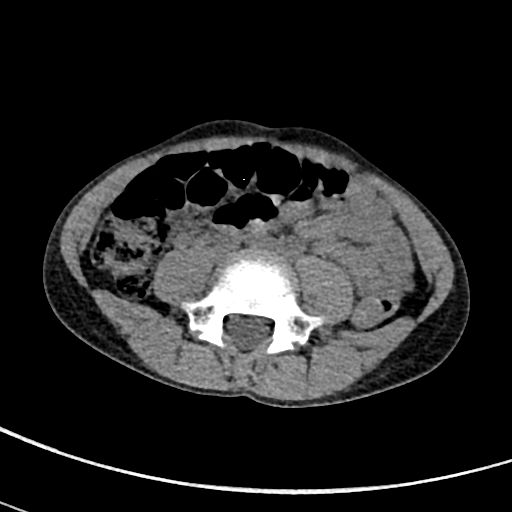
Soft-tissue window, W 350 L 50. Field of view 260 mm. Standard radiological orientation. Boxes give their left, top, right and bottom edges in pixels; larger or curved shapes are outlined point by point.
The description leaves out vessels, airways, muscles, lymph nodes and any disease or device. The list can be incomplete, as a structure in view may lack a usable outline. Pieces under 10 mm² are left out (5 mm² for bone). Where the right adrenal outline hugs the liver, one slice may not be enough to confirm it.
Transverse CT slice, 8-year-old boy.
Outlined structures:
[{"structure": "large bowel", "location": ["outline (106, 215) (113, 219) (117, 232) (125, 238) (148, 244) (165, 243) (169, 246) (169, 250) (153, 272) (151, 292) (144, 300) (133, 301) (121, 296) (115, 288) (114, 279) (105, 270) (93, 268) (88, 261) (92, 238) (100, 220)", "left=350, top=291, right=403, bottom=330"]},
{"structure": "small bowel", "location": ["outline (255, 140) (274, 142) (303, 157) (367, 178) (385, 198) (407, 238) (413, 259) (414, 290) (382, 290) (357, 297) (354, 282) (343, 266) (310, 254) (306, 244) (291, 233) (269, 233) (227, 253) (214, 255) (197, 246) (173, 248) (167, 242) (133, 239) (121, 234) (115, 218) (106, 212) (121, 188) (164, 154) (228, 147)"]},
{"structure": "bone", "location": ["outline (242, 262) (275, 268) (289, 283) (297, 307) (304, 314) (318, 319) (303, 342) (294, 341) (289, 349) (270, 352) (275, 323) (269, 317) (252, 313) (226, 314) (221, 321) (220, 344) (203, 339) (201, 332) (191, 327) (184, 304) (206, 298) (221, 278)"]},
{"structure": "body surface (skin)", "location": ["outline (215, 119) (241, 119) (271, 126) (305, 126) (332, 134) (398, 181) (433, 213) (459, 251) (469, 287) (469, 310) (464, 329) (452, 351) (437, 367) (413, 381) (359, 399) (313, 407) (278, 407) (242, 397) (192, 393) (160, 383) (100, 353) (64, 326) (48, 301) (43, 282) (46, 245) (64, 207) (80, 189) (116, 162) (186, 128)"]}]